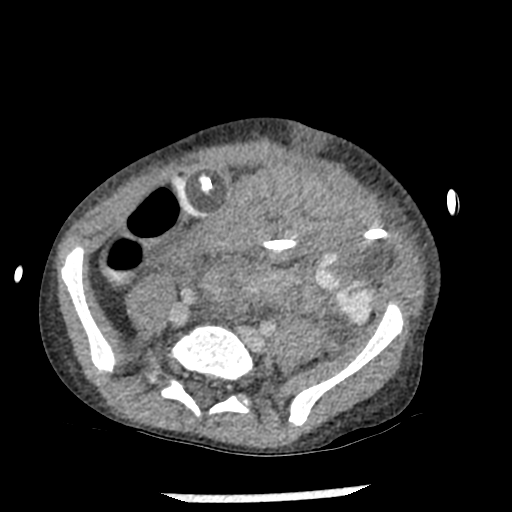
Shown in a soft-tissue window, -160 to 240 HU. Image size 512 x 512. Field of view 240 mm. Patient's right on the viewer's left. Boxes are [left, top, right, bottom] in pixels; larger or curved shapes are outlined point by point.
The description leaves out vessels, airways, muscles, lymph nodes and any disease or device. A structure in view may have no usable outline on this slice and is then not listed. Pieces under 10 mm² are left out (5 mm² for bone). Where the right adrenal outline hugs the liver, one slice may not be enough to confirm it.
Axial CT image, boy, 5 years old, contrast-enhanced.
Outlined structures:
[{"structure": "large intestine", "location": ["outline 219,162 239,167 231,176 230,194 223,208 210,216 183,217 171,231 151,243 143,265 130,282 121,287 109,284 100,271 99,256 132,210 176,172", "outline 223,258 269,264 307,278 323,295 325,316 316,319 276,308 252,308 239,314 217,311 205,298 201,282 208,269"]},
{"structure": "small intestine", "location": ["outline 280,162 321,174 348,190 371,210 389,239 387,264 365,327 352,346 336,355 326,350 320,333 320,326 329,311 326,297 306,265 299,260 272,263 244,255 208,253 186,276 164,275 147,266 152,246 171,233 182,219 217,215 227,206 234,181 240,174 254,173"]},
{"structure": "bones", "location": ["outline 77,247 81,248 83,251 81,280 87,308 114,357 114,363 110,371 100,370 92,361 88,335 75,308 68,287 62,278 61,270 65,264 66,258", "outline 172,381 175,381 180,384 183,390 194,401 199,410 199,415 197,415 178,399 164,397 162,395 162,390 169,387", "outline 206,326 219,327 231,332 247,351 251,359 251,368 240,376 231,379 189,369 183,365 174,356 173,348 182,338 188,336 195,329", "[210, 396, 247, 413]", "outline 390,304 395,305 399,309 402,319 401,330 384,348 360,368 326,390 313,403 302,424 296,425 291,422 289,420 290,409 297,395 305,389 328,380 345,369 367,345"]},
{"structure": "skin surface", "location": ["outline 251,117 294,120 345,138 374,156 400,181 419,207 433,235 440,263 437,304 425,337 419,381 408,404 384,423 351,433 315,451 295,455 228,453 162,439 117,423 90,407 67,387 48,358 40,331 39,297 44,267 61,227 80,202 116,172 167,144 210,126"]}]